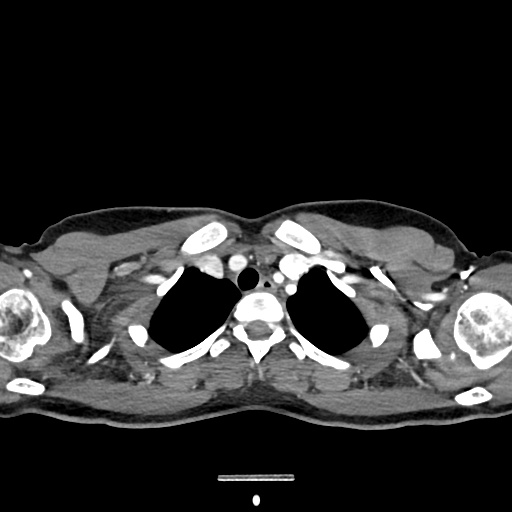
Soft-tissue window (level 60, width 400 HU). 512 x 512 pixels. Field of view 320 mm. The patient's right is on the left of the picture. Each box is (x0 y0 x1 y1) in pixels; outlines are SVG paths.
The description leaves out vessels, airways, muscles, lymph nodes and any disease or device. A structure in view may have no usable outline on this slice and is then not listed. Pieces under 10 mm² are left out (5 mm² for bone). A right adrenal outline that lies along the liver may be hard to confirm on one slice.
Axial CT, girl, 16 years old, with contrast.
Structures:
Right lung at outline M190 268L216 280H228L238 299L222 323L206 337L186 349L173 351L150 334V327L164 297Z. Spinal canal: (245 320 270 339). The esophagus is at outline M260 273L267 277L276 285L277 288L274 294L268 291H254L259 283Z. Left lung: outline M311 270H319L326 275L355 307L366 327L365 334L359 342L338 353H329L307 339L298 330L288 311V299L297 292L301 278Z. The skeleton is at outline M12 289L23 290L33 295L47 317L51 331L46 342L36 344L31 353L20 361L4 358L0 349L1 335L4 332L0 316V300L2 294Z; (7 378 43 394); outline M64 301H68L80 313L82 317L83 337L80 341L75 340L72 336L68 316L62 307V303Z; (90 346 108 362); (128 326 147 345); outline M180 267L182 268V272L177 280L166 292L162 295H159L157 293L158 287L165 280L169 279Z; outline M220 328L223 329L217 338L219 340H225L228 343V345L218 354L213 355L207 351L199 357L183 363L178 367H169L162 362V359L164 358L184 352L196 346Z; (182 222 226 253); outline M256 292H266L277 300L283 314L275 324L284 333V337L273 344L258 361H255L247 344L234 334V328L240 323L235 315L236 307L245 296Z with a hole M254 319H261L267 322L273 329V333L267 339L251 340L247 337L243 324Z; outline M287 220L300 225L315 237L319 243L318 254L313 252H306L296 245H290L281 240L276 235V231L282 223Z; outline M292 330H294L319 350L347 363V367L344 369H337L332 366L322 364L307 355L302 358L298 357L290 347L291 344H297L299 342L297 337L292 332Z; (329 273 354 296); (370 324 387 346); (414 330 440 358); outline M483 292L499 296L510 304L511 310V332L508 340L510 350L499 361L485 369L477 367L469 354L458 346L454 338V324L460 307L472 296Z; (456 388 490 405). Outer skin contour at outline M352 199L383 201L427 214L444 224L469 249L480 254L510 251V415L446 425H409L375 430L320 425L257 410L141 429L65 421L37 414L1 417V244L31 242L68 216L104 208L198 206L258 216L301 202Z.